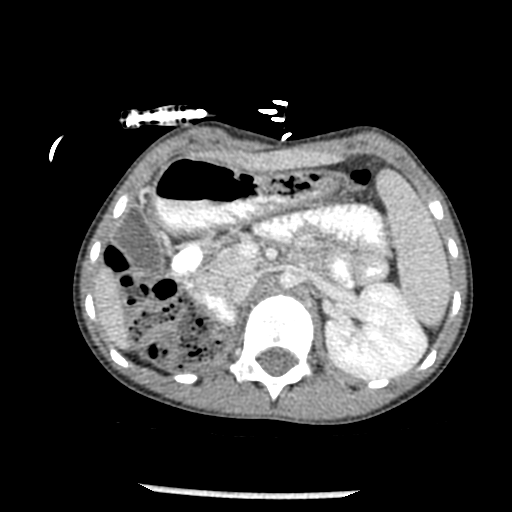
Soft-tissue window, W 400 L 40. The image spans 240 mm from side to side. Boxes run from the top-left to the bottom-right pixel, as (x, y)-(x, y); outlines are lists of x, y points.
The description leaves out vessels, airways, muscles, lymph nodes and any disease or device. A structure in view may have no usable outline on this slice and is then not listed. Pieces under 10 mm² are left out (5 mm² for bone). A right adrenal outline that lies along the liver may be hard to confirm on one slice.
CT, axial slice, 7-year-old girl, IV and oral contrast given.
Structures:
[{"structure": "spinal canal", "location": ["outline (269, 347) (283, 348) (291, 352) (294, 357) (293, 364) (280, 375) (276, 376) (269, 374) (260, 364) (260, 352) (263, 349)"]},
{"structure": "liver", "location": ["outline (103, 268) (111, 275) (117, 288) (127, 341) (126, 347) (122, 347) (106, 334) (97, 314) (95, 304) (95, 279)", "outline (290, 150) (328, 154) (334, 155) (335, 157) (328, 161) (285, 168) (253, 169) (209, 157) (202, 153) (205, 151) (266, 153)"], "area": "7.4 cm²"},
{"structure": "gallbladder", "location": ["outline (132, 203) (136, 203) (140, 207) (162, 250) (163, 263) (161, 269) (156, 274) (147, 274) (134, 266) (128, 259) (126, 252) (109, 237) (116, 223)"], "area": "5.0 cm²"},
{"structure": "spleen", "location": ["outline (384, 169) (396, 172) (411, 187) (429, 215) (441, 242) (449, 275) (449, 292) (441, 316) (432, 324) (415, 312) (402, 289) (388, 207) (377, 186) (378, 175)"], "area": "13.4 cm²"},
{"structure": "stomach", "location": ["outline (176, 156) (212, 160) (251, 174) (322, 170) (334, 173) (340, 183) (331, 194) (257, 219) (175, 235) (150, 217) (147, 198) (158, 170)"], "area": "21.6 cm²"},
{"structure": "pancreas", "location": ["outline (233, 245) (236, 246) (236, 251) (242, 258) (252, 261) (255, 264) (248, 272) (244, 273) (233, 286) (228, 287) (214, 285) (204, 276) (203, 270) (217, 255)"], "area": "2.9 cm²"},
{"structure": "duodenum", "location": ["outline (196, 276) (201, 278) (208, 285) (231, 294) (231, 300) (234, 310) (234, 323) (232, 325) (225, 325) (217, 321) (190, 291) (190, 283)"], "area": "2.7 cm²"},
{"structure": "small intestine", "location": ["outline (194, 246) (200, 246) (203, 250) (202, 260) (200, 264) (188, 270) (175, 270) (170, 266) (170, 258) (177, 251) (186, 247)", "outline (347, 203) (363, 203) (371, 207) (385, 224) (392, 248) (387, 274) (358, 287) (347, 287) (336, 280) (326, 262) (326, 247) (320, 238) (297, 244) (264, 237) (250, 227) (287, 212)"], "area": "16.4 cm²"},
{"structure": "large intestine", "location": ["outline (107, 243) (122, 251) (137, 278) (157, 280) (172, 274) (230, 339) (229, 356) (198, 371) (172, 374) (136, 356) (130, 347) (117, 279) (100, 257) (101, 249)", "outline (358, 165) (371, 167) (374, 171) (373, 178) (366, 191) (362, 193) (349, 193) (346, 191) (345, 188) (345, 173) (348, 168)"], "area": "20.1 cm²"},
{"structure": "left kidney", "location": ["outline (376, 282) (388, 282) (397, 287) (417, 320) (427, 347) (406, 372) (392, 377) (364, 379) (344, 371) (333, 362) (326, 344) (325, 324) (330, 320) (347, 319) (356, 308) (362, 290)"], "area": "15.2 cm²"},
{"structure": "bones", "location": ["(85, 295)-(94, 318)", "(90, 241)-(100, 261)", "(110, 349)-(128, 367)", "(113, 195)-(127, 217)", "(175, 374)-(196, 383)", "outline (280, 294) (292, 297) (305, 308) (310, 315) (313, 331) (306, 357) (309, 373) (295, 382) (287, 383) (273, 398) (260, 381) (239, 381) (230, 366) (240, 358) (244, 348) (244, 334) (252, 310) (266, 298) with a hole (273, 345) (287, 348) (299, 359) (297, 365) (278, 377) (267, 374) (254, 359) (261, 350)", "(368, 378)-(388, 388)", "(419, 350)-(436, 369)", "(429, 200)-(443, 219)", "(448, 239)-(458, 257)", "(452, 291)-(460, 314)"]},
{"structure": "skin surface", "location": ["outline (193, 121) (224, 122) (268, 134) (280, 141) (369, 126) (393, 135) (415, 154) (442, 188) (455, 211) (467, 243) (473, 283) (471, 314) (464, 336) (447, 365) (428, 386) (405, 402) (368, 419) (343, 425) (302, 425) (215, 417) (179, 409) (134, 391) (101, 364) (87, 344) (74, 310) (74, 272) (82, 242) (100, 207) (146, 146)"]}]